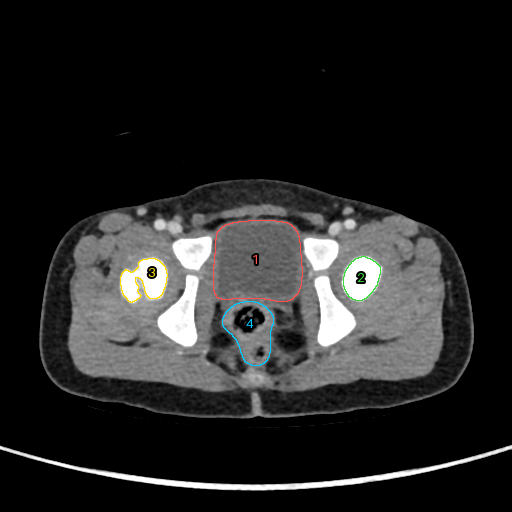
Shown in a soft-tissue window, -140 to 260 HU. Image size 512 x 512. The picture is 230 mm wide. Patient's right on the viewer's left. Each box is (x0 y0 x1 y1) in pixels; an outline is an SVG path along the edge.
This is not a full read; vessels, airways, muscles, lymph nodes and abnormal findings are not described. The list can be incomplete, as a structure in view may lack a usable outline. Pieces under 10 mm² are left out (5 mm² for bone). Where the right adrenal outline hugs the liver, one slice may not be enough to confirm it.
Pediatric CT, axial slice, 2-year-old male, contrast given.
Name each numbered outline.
1: bladder
2: head of the left femur
3: head of the right femur
4: rectum
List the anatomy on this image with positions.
Head of the right femur: (120 258 167 302)
Bladder: outline M248 220L287 222L297 231L302 277L299 291L292 299L216 297L213 290L216 233L225 224Z
Rectum: (222 301 273 365)
Head of the left femur: (343 256 380 300)
Remaining bones: outline M188 275H192L197 278V288L193 310V321L197 337L192 345L185 346L173 340L160 329L158 326V318L183 295L186 285V276Z; (172 236 211 270); (304 238 338 270); outline M319 276H326L328 278L331 292L353 316L355 321V325L347 334L337 341L325 346L318 341L321 313L315 280Z
Body surface (skin): outline M231 179H272L301 184L381 206L439 232L459 258L472 308L473 344L459 378L434 396L396 407L288 419L220 420L165 415L87 399L59 387L42 362L39 325L46 276L64 235L93 214Z